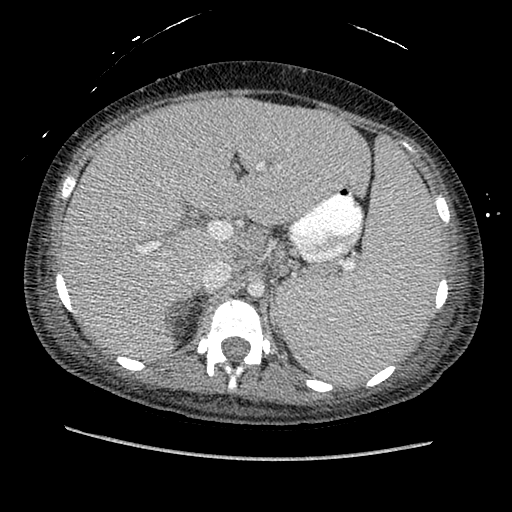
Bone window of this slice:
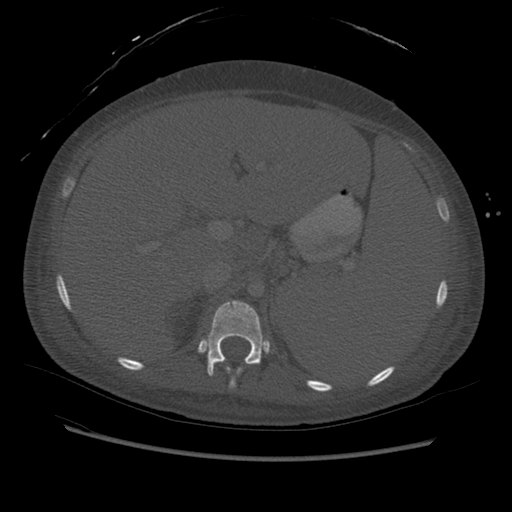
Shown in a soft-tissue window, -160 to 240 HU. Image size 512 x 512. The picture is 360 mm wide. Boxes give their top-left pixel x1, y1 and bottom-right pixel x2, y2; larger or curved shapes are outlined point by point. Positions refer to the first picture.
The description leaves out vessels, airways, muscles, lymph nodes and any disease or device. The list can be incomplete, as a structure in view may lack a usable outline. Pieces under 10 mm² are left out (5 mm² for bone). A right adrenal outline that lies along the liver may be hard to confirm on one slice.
Transverse CT slice, girl, 12 years old, with intravenous and oral contrast.
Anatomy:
| Structure | Location |
|---|---|
| Liver | outline [230, 96, 320, 110, 348, 123, 370, 149, 367, 197, 362, 200, 348, 187, 341, 186, 281, 227, 259, 225, 240, 218, 210, 218, 205, 229, 219, 242, 220, 257, 205, 268, 197, 294, 177, 301, 167, 310, 167, 328, 176, 349, 148, 358, 118, 353, 99, 341, 85, 326, 67, 288, 62, 253, 63, 228, 72, 194, 96, 151, 128, 125, 166, 108]; about 225.7 cm² on this slice |
| Spinal canal | outline [229, 336, 240, 336, 249, 342, 249, 351, 244, 358, 238, 361, 234, 361, 224, 355, 221, 348, 221, 343, 224, 339] |
| Left adrenal gland | x1=270 y1=291 x2=275 y2=328 |
| Spleen | outline [381, 135, 389, 136, 397, 143, 429, 192, 441, 236, 440, 278, 425, 324, 396, 360, 364, 380, 335, 379, 308, 371, 294, 357, 278, 322, 276, 295, 286, 281, 326, 279, 351, 273, 356, 268, 370, 208, 373, 147]; about 108.5 cm² on this slice |
| Stomach | outline [342, 188, 348, 189, 355, 196, 364, 212, 363, 230, 357, 243, 347, 254, 334, 261, 317, 263, 305, 261, 297, 254, 290, 240, 289, 225]; about 19.7 cm² on this slice |
| Skeleton | outline [59, 274, 63, 278, 72, 310, 68, 309, 65, 306, 59, 296, 56, 287, 57, 276]; x1=62 y1=178 x2=74 y2=196; outline [118, 357, 125, 357, 136, 360, 142, 363, 143, 367, 139, 370, 130, 370, 124, 367, 117, 360]; outline [232, 300, 244, 302, 254, 309, 259, 318, 262, 338, 269, 342, 270, 350, 267, 353, 263, 349, 261, 350, 259, 363, 247, 364, 244, 358, 249, 354, 250, 343, 238, 335, 226, 337, 220, 344, 221, 353, 225, 359, 222, 362, 216, 362, 213, 374, 209, 375, 207, 372, 207, 351, 199, 352, 197, 349, 198, 344, 203, 338, 206, 339, 208, 337, 213, 315, 218, 307, 226, 301]; x1=229 y1=376 x2=235 y2=388; outline [310, 379, 325, 382, 330, 384, 332, 387, 327, 391, 317, 391, 307, 385, 306, 381]; outline [389, 366, 393, 366, 394, 369, 384, 380, 371, 386, 367, 384, 368, 381, 376, 374]; outline [442, 280, 445, 280, 447, 286, 447, 294, 444, 302, 439, 307, 437, 307, 435, 300, 439, 284]; outline [438, 198, 442, 198, 447, 206, 449, 212, 449, 218, 447, 221, 443, 220, 438, 213, 436, 206, 436, 200] |
| Outer skin contour | outline [233, 60, 300, 66, 366, 88, 394, 104, 415, 122, 457, 174, 475, 214, 481, 241, 481, 311, 475, 331, 463, 352, 431, 386, 414, 398, 371, 413, 326, 423, 276, 426, 202, 421, 134, 403, 83, 381, 62, 368, 38, 338, 26, 307, 24, 260, 38, 194, 62, 145, 101, 109, 155, 80, 195, 66] |